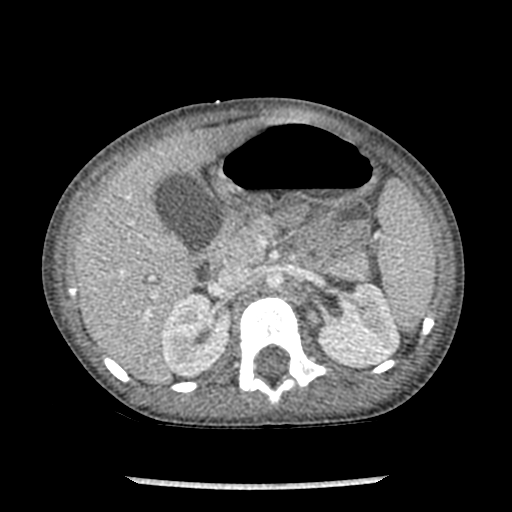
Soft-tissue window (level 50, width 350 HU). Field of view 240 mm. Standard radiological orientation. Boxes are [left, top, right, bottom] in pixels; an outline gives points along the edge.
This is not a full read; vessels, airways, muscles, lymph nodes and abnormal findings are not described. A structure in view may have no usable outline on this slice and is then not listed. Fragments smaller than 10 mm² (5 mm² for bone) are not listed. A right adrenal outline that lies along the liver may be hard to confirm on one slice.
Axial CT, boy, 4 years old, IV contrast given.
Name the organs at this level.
Liver, gallbladder, right kidney, duodenum, stomach, pancreas, vertebral canal, left kidney and spleen.
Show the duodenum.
Outline 245,205 250,208 250,211 242,224 231,234 212,278 205,284 196,285 198,260 222,230 226,222 226,208 230,207 241,209.
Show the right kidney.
Outline 193,293 199,293 207,300 208,312 211,315 220,316 225,312 228,314 229,331 221,355 200,373 183,377 169,367 163,351 162,337 173,307.
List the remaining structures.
- Liver: outline 251,120 257,121 252,129 200,167 165,170 151,185 151,208 166,233 184,248 192,276 191,287 169,306 159,331 159,351 170,381 166,385 151,383 119,363 90,332 76,263 86,220 102,189 138,154 182,134 225,128
- Gallbladder: outline 170,172 183,172 199,178 224,211 220,228 196,256 190,255 187,247 163,224 154,205 153,191 156,183 161,176
- Stomach: outline 285,120 325,126 362,146 379,165 375,188 344,208 321,203 300,192 292,194 275,208 260,201 245,201 236,206 227,203 210,186 202,170 260,127
- Pancreas: [225, 215, 278, 266]
- Vertebral canal: [254, 344, 289, 378]
- Left kidney: outline 360,283 371,283 379,288 395,325 398,339 397,346 387,358 368,366 343,363 329,355 320,344 323,325 340,313 342,298
- Spleen: outline 392,176 403,181 415,195 426,217 435,249 436,273 431,301 424,316 411,329 402,329 396,320 380,261 383,232 379,207
- Bone: [70, 288, 75, 294]; [104, 358, 128, 381]; [172, 382, 195, 392]; outline 268,297 279,298 291,308 296,319 303,353 310,361 325,369 324,373 301,386 289,372 289,353 278,344 265,345 253,357 253,377 262,381 272,391 286,380 293,381 293,384 284,389 273,402 259,389 242,389 239,380 242,360 240,345 242,315 251,303; [374, 360, 393, 373]; [423, 318, 433, 333]
- Body surface (skin): outline 251,97 306,100 343,111 372,125 423,165 441,188 455,217 464,264 463,299 455,333 443,359 424,385 407,401 376,418 344,425 257,429 204,429 159,423 122,404 88,373 66,343 48,308 42,284 44,239 60,197 81,168 110,142 164,112 191,104